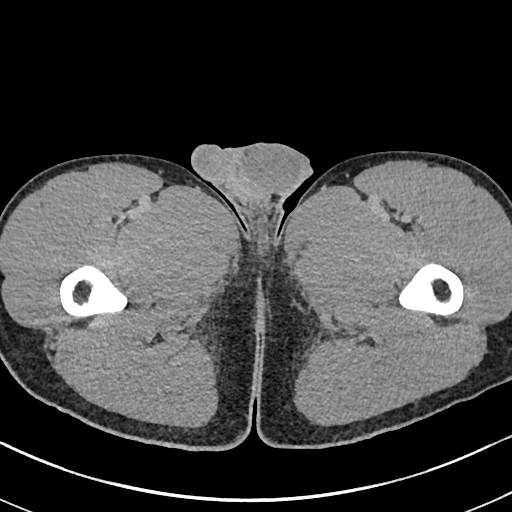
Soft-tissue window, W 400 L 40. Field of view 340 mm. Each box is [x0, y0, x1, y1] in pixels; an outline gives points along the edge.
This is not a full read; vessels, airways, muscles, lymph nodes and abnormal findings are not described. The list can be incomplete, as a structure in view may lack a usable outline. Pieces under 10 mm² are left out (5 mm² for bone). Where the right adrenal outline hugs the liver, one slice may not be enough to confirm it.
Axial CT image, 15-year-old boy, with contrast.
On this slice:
Gonad (testis): [241, 144, 301, 192]; 10.8 cm²
Bones: [59, 265, 127, 316]; [399, 263, 463, 314]
Skin surface: outline 264,142 295,149 317,173 349,158 374,152 412,150 444,154 477,167 508,194 511,200 510,382 431,417 358,443 299,450 274,447 255,435 221,451 183,451 147,445 95,429 30,395 0,360 1,208 34,176 68,160 104,154 139,154 183,164 204,145 236,147